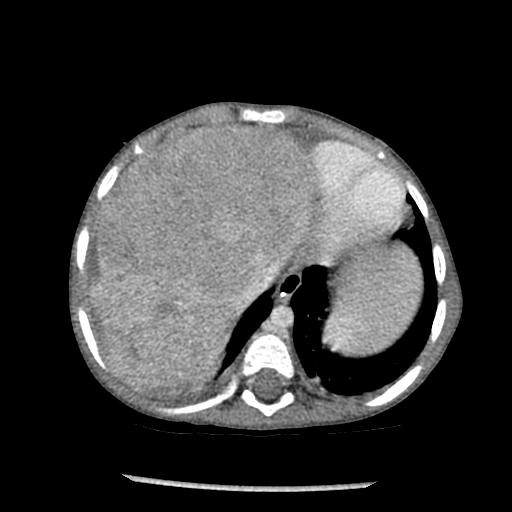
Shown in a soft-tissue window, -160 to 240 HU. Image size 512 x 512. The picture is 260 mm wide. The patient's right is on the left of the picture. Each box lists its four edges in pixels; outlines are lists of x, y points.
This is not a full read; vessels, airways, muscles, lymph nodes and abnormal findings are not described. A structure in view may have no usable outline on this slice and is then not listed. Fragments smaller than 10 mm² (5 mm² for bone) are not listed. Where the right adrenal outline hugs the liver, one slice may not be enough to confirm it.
Transverse CT slice, male, 3 years old, with intravenous and oral contrast.
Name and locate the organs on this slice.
Spinal canal at outline (267, 369) (277, 372) (281, 376) (283, 382) (282, 393) (279, 396) (271, 399) (265, 399) (260, 397) (254, 390) (253, 386) (255, 375) (258, 372). Right lung: outline (269, 289) (273, 289) (274, 298) (273, 307) (269, 315) (250, 337) (234, 361) (223, 369) (222, 360) (225, 355) (225, 348) (236, 323) (243, 312) (261, 294); about 4.0 cm² on this slice. Left lung: outline (413, 205) (421, 213) (429, 235) (437, 284) (437, 304) (425, 344) (411, 364) (389, 383) (358, 395) (334, 393) (322, 384) (318, 375) (310, 377) (306, 373) (294, 347) (294, 311) (290, 300) (302, 282) (302, 271) (316, 264) (326, 272) (327, 315) (320, 326) (323, 348) (350, 359) (369, 358) (386, 351) (410, 327) (424, 295) (424, 270) (420, 258) (395, 235) (414, 224); about 22.6 cm² on this slice. The heart is at outline (326, 139) (338, 139) (364, 151) (403, 184) (404, 201) (399, 217) (379, 237) (360, 244) (348, 243) (341, 248) (329, 237) (313, 159) (316, 145); about 18.4 cm² on this slice. Esophagus at outline (292, 270) (298, 271) (301, 274) (301, 282) (299, 286) (288, 298) (279, 299) (273, 297) (272, 292) (278, 281) (284, 274); about 1.5 cm² on this slice. The liver is at outline (227, 124) (271, 126) (287, 133) (300, 145) (309, 163) (326, 230) (316, 248) (264, 288) (239, 315) (229, 331) (215, 372) (206, 384) (181, 393) (145, 392) (127, 384) (114, 373) (98, 337) (89, 289) (98, 216) (117, 178) (142, 154) (190, 130); outline (383, 242) (397, 242) (409, 248) (418, 263) (422, 279) (421, 293) (413, 314) (398, 336) (386, 347) (380, 345) (386, 320) (373, 303) (354, 296) (342, 300) (334, 297) (334, 286) (342, 263) (354, 248); about 128.8 cm² on this slice. Spleen at outline (349, 298) (358, 298) (367, 302) (382, 317) (385, 330) (383, 340) (375, 350) (368, 353) (348, 355) (332, 348) (325, 340) (328, 325) (335, 308); about 6.9 cm² on this slice. The skeleton is at left=77, top=230, right=88, bottom=267; outline (80, 310) (83, 311) (87, 317) (89, 327) (95, 342) (96, 351) (103, 365) (101, 365) (96, 360) (86, 341) (79, 319); left=98, top=167, right=117, bottom=196; outline (234, 378) (236, 380) (235, 388) (231, 395) (210, 406) (199, 410) (191, 412) (176, 411) (180, 408) (206, 402) (221, 395) (228, 389); outline (245, 390) (252, 393) (254, 399) (265, 406) (277, 404) (287, 393) (290, 393) (293, 397) (288, 404) (276, 409) (270, 415) (266, 415) (259, 408) (250, 405) (246, 402) (242, 397); outline (269, 334) (276, 337) (285, 346) (291, 362) (291, 375) (289, 377) (275, 368) (269, 366) (262, 366) (252, 373) (245, 374) (243, 372) (243, 365) (246, 354) (252, 344) (260, 337); left=244, top=110, right=283, bottom=122; outline (417, 367) (419, 367) (417, 375) (404, 390) (384, 403) (378, 405) (369, 405) (369, 402) (381, 396) (408, 372); left=407, top=183, right=427, bottom=215; left=432, top=301, right=445, bottom=339; left=434, top=246, right=445, bottom=281. Outer skin contour at outline (223, 101) (295, 105) (343, 120) (393, 149) (424, 188) (455, 265) (461, 290) (461, 312) (453, 335) (433, 369) (410, 394) (390, 408) (351, 423) (301, 429) (243, 430) (189, 425) (156, 419) (130, 408) (109, 393) (86, 364) (70, 318) (68, 273) (76, 228) (96, 180) (117, 151) (142, 131) (190, 108).